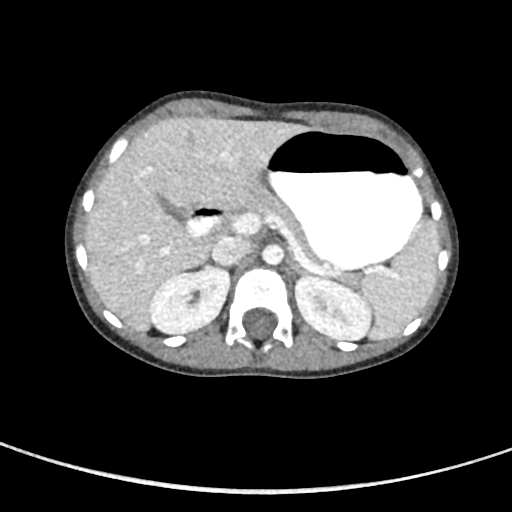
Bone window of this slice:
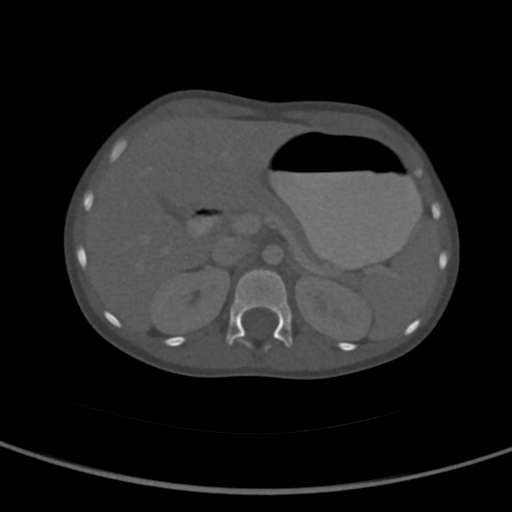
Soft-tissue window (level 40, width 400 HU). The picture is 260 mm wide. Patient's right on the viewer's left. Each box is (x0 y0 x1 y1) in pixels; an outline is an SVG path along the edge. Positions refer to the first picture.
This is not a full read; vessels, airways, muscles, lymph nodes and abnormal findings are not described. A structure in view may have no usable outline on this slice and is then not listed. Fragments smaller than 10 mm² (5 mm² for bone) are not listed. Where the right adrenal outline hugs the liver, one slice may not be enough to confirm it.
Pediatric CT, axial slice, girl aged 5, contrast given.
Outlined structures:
Liver: outline M175 118L281 122L305 127L273 145L259 170V184L231 205L203 203L179 206L163 192L155 195L157 207L183 227L196 249L207 258L203 263L169 276L156 287L148 303L151 326L141 331L113 314L98 295L90 276L85 233L98 189L117 161L147 129Z; about 56.8 cm² on this slice
Right kidney: outline M213 267L223 269L229 277L228 290L216 316L206 324L183 333L172 334L159 330L152 323L149 312L150 302L156 290L174 276Z; about 10.2 cm² on this slice
Gallbladder: (156 194 178 215)
Duodenum: outline M204 205L219 206L224 211L221 220L210 230L208 234L209 247L205 253L197 248L185 226V218L188 212L195 207Z; about 3.0 cm² on this slice
Pancreas: outline M256 188H263L267 190L285 207L295 221L309 251L318 260L317 263L311 261L306 256L286 224L276 214L270 211L260 212L253 210L246 211L238 215L232 214V208Z; (335 272 361 290); about 4.5 cm² on this slice
Spinal canal: outline M257 308L268 310L275 317V325L273 330L268 336L263 338H256L250 335L243 323L246 314L249 311Z
Stomach: outline M305 129L368 134L392 146L406 163L421 195V215L405 243L385 261L354 270L334 269L314 253L298 223L268 183L265 164L273 148L284 138Z; about 41.7 cm² on this slice
Left adrenal gland: (294 264 308 274)
Left kidney: outline M304 276L325 278L358 294L367 303L371 313L367 332L360 338L346 340L331 337L314 328L302 315L295 295L296 283Z; about 9.2 cm² on this slice
Spleen: outline M425 218L432 220L437 229L436 272L431 292L421 310L399 333L370 340L368 334L375 320L362 293L360 282L368 275L400 278L391 266V261L406 245L414 228Z; about 13.4 cm² on this slice
Skeleton: (76 245 87 269); (83 191 94 211); (104 311 121 327); (110 139 127 162); (164 335 185 346); outline M254 269L273 271L284 284L286 301L291 313L290 335L292 342L288 347L273 336L278 324L277 314L263 306L252 307L246 310L241 317V324L245 332L241 339L248 342L250 347L236 338L231 344L226 341L230 327V308L234 301L236 286L242 276Z; (337 341 356 351); (404 319 420 335); (431 202 441 219); (438 251 447 269)
Outer skin contour: outline M187 90L220 92L268 102L354 104L388 116L413 137L449 200L458 239L453 289L440 317L422 340L389 361L329 377L195 376L168 371L137 359L112 344L93 327L76 299L66 265L64 232L72 196L86 168L117 128L154 100Z